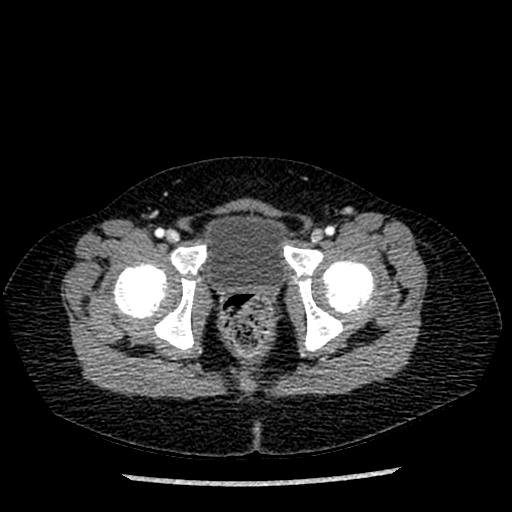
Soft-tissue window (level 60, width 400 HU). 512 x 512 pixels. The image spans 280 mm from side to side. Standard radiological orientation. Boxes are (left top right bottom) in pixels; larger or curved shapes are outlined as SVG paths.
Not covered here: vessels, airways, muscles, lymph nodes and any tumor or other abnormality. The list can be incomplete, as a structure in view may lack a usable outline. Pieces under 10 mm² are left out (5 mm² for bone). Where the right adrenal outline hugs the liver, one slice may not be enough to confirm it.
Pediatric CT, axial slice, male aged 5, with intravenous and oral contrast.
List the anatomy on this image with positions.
The urinary bladder is at outline M232 216L265 218L282 226L285 233L282 243L285 277L277 287L219 289L210 284L207 276L209 248L205 229L213 220Z. Rectum at outline M240 290H252L263 294L270 300L274 310V324L271 335L259 353L251 359L240 356L232 349L223 335L219 321V308L222 300L228 294Z. The right femoral head is at outline M137 265H148L159 270L167 282V296L164 304L157 312L147 317H138L124 313L119 308L115 298V287L118 278L126 269Z. Left femoral head: outline M341 261L357 262L367 269L372 279V290L369 298L364 305L356 311H339L328 301L325 294L324 279L326 273L333 265Z. Other bones: outline M182 278L189 281L193 280L195 282L190 312V329L194 342L191 347H188L184 350L157 336L154 330V327L179 305L183 295L181 281Z; outline M196 245L205 246V259L197 269L195 274L192 273L190 270H188L185 274L181 273L170 259L171 255L175 250L180 247H191Z; outline M287 245L301 249L316 250L322 254L323 256L321 261L314 268L311 275H308L304 272L298 276L297 272L286 260L284 255V248Z; outline M308 278L311 280V296L315 305L335 319L342 320L340 323L342 325V330L321 347L314 350H309L306 348L305 338L308 330L307 314L301 298L300 286L295 281L296 279L299 282L305 281Z. Skin surface at outline M228 156L284 158L312 164L338 174L385 200L424 214L448 229L480 267L495 296L500 315L495 344L473 388L452 403L383 435L334 451L292 457L246 455L205 459L153 451L97 435L60 417L34 383L12 332L3 290L14 269L47 233L99 210L145 178L174 166Z.